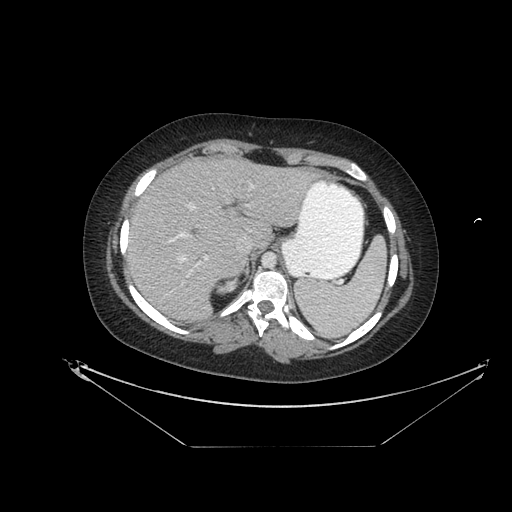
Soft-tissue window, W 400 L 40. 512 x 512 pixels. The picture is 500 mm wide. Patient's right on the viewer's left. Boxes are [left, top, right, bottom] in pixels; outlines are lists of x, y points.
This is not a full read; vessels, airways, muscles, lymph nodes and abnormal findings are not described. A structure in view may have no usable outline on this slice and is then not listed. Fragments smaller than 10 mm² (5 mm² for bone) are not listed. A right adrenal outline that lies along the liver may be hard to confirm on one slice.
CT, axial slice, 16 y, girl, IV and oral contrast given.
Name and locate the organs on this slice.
| Organ or tissue | Where |
|---|---|
| Spinal canal | [258, 300, 273, 314] |
| Liver | outline 198,158 238,160 323,175 314,179 305,190 295,223 288,227 273,226 271,230 275,237 267,247 255,248 236,274 214,284 209,295 212,313 200,321 185,323 156,308 136,286 128,264 129,226 138,199 156,176 176,164 |
| Spleen | outline 377,234 380,234 385,242 386,267 383,286 375,306 359,325 346,334 334,338 322,336 302,313 294,295 294,284 301,279 316,279 339,286 345,285 354,275 |
| Stomach | outline 318,180 343,185 362,204 364,231 361,253 356,263 341,276 295,277 286,269 280,241 296,232 304,198 310,186 |
| Right adrenal gland | outline 247,262 249,267 248,276 243,282 242,281 245,277 244,273 236,277 244,269 |
| Right kidney | [219, 280, 237, 292] |
| Bones | [120, 220, 128, 252]; outline 130,286 132,286 152,307 156,309 173,326 181,330 184,330 186,333 179,333 173,331 152,319 136,303 131,294; outline 152,170 155,171 153,178 142,192 137,195 135,193 135,188 138,182 144,175; outline 271,271 280,274 287,287 284,303 284,305 287,306 287,310 284,310 283,306 281,307 286,321 288,323 290,317 298,320 313,336 312,339 307,340 299,336 292,331 289,325 286,327 275,318 265,317 274,309 274,305 269,299 263,299 256,305 260,312 256,317 268,323 261,335 248,313 251,310 248,306 253,303 252,299 245,301 236,310 222,315 222,312 245,291 254,290 254,280 258,274; outline 377,313 380,314 378,320 363,335 345,345 331,348 343,342 354,330 363,325; outline 352,164 355,165 364,174 364,179 359,179 347,171 348,170 350,172 352,170; [383, 207, 395, 232]; [388, 255, 397, 285] |
| Skin surface | outline 210,112 266,118 311,118 342,124 373,139 403,167 431,215 437,239 439,271 433,302 424,322 397,352 377,365 333,379 311,383 263,383 201,373 162,361 122,343 102,324 90,300 82,257 86,213 96,188 115,162 151,132 174,120 |